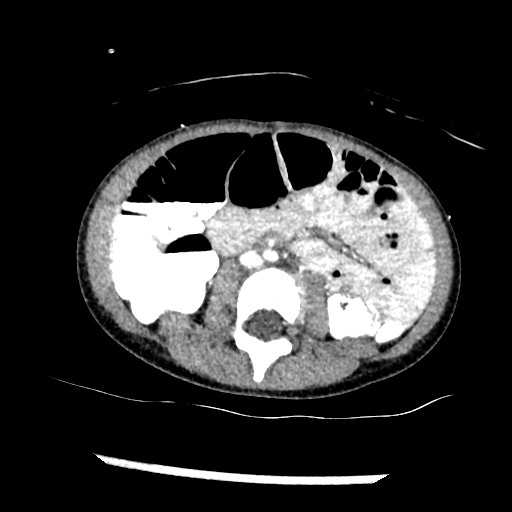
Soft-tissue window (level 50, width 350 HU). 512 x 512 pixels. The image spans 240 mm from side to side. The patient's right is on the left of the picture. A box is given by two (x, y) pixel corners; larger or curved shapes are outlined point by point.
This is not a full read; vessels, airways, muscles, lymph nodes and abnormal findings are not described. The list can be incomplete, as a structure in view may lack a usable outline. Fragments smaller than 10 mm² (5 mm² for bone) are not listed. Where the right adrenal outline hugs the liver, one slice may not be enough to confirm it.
Axial CT image, boy, 3 years old, IV contrast given.
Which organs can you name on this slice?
Liver, large intestine and small intestine.
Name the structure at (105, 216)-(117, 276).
Liver.
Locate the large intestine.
Outline (272, 129) (308, 132) (326, 140) (333, 155) (329, 174) (316, 185) (261, 208) (240, 207) (228, 198) (204, 225) (205, 233) (219, 256) (219, 267) (205, 283) (200, 307) (193, 313) (163, 311) (151, 323) (138, 320) (117, 292) (113, 277) (118, 206) (140, 173) (166, 149) (183, 140) (219, 131) (245, 130) (253, 135); outline (337, 292) (351, 294) (371, 303) (381, 315) (401, 326) (404, 332) (397, 338) (381, 344) (369, 338) (359, 336) (343, 337) (338, 340) (333, 339) (329, 330) (326, 299).
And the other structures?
- Small intestine: outline (332, 142) (354, 148) (377, 161) (408, 190) (431, 226) (437, 252) (435, 281) (423, 312) (407, 328) (360, 295) (343, 290) (327, 292) (323, 277) (296, 259) (284, 239) (275, 233) (267, 233) (243, 251) (228, 255) (219, 253) (208, 236) (206, 224) (227, 204) (246, 211) (264, 210) (287, 196) (323, 183) (334, 166)
- Bones: outline (272, 268) (281, 270) (292, 277) (300, 310) (293, 322) (289, 322) (275, 309) (263, 307) (251, 313) (242, 322) (241, 329) (260, 341) (268, 342) (284, 338) (292, 346) (288, 353) (278, 356) (266, 368) (262, 379) (257, 382) (253, 378) (254, 370) (249, 354) (240, 349) (235, 342) (233, 334) (237, 322) (236, 304) (239, 291) (251, 275)
- Skin surface: outline (218, 120) (309, 125) (337, 130) (397, 160) (428, 185) (453, 228) (461, 276) (451, 319) (438, 341) (423, 357) (395, 375) (338, 395) (316, 399) (272, 399) (223, 393) (176, 378) (141, 360) (102, 329) (82, 295) (76, 262) (80, 223) (92, 194) (119, 161) (141, 146) (174, 130)